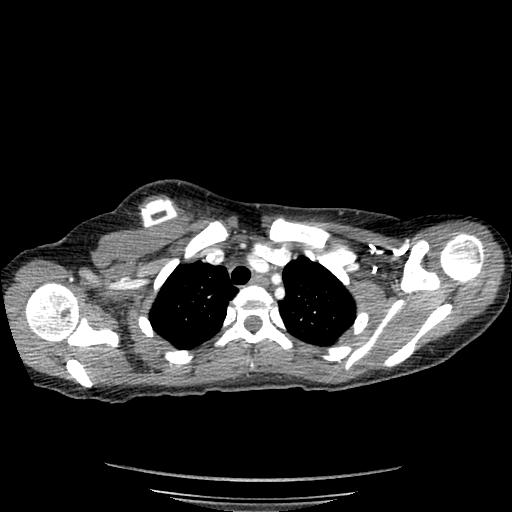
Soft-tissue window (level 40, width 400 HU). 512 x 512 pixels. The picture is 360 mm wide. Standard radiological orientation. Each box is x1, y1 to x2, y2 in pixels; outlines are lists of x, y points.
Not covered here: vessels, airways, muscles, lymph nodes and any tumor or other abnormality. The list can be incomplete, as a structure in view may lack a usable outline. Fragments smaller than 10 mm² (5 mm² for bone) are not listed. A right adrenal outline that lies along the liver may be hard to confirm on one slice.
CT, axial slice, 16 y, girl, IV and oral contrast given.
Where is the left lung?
Outline [300, 255, 326, 268, 348, 290, 355, 302, 353, 323, 328, 346, 312, 345, 294, 337, 287, 331, 280, 315, 278, 303, 285, 294, 282, 270].
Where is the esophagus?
At x1=250 y1=275 x2=269 y2=285.
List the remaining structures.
Spinal canal: x1=245 y1=316 x2=261 y2=332
Right lung: outline [196, 262, 222, 266, 237, 290, 227, 302, 219, 329, 193, 347, 181, 348, 152, 326, 150, 312, 169, 276, 179, 266]
Right breast: outline [165, 179, 182, 180, 195, 184, 207, 190, 209, 194, 199, 199, 157, 206, 137, 214, 122, 214, 116, 211, 119, 204, 137, 189, 152, 182]
Skeleton: outline [45, 284, 58, 284, 67, 288, 77, 300, 79, 317, 84, 318, 94, 330, 108, 329, 114, 332, 117, 335, 117, 344, 111, 346, 99, 343, 88, 348, 80, 348, 71, 345, 66, 338, 51, 341, 39, 336, 28, 323, 26, 305, 32, 294]; outline [69, 360, 76, 360, 82, 365, 87, 372, 91, 382, 89, 386, 81, 384, 70, 375, 66, 367]; x1=139 y1=316 x2=152 y2=337; outline [172, 260, 177, 260, 178, 263, 163, 282, 157, 288, 155, 288, 154, 281, 156, 277, 161, 270]; x1=166 y1=350 x2=190 y2=365; outline [212, 222, 218, 222, 224, 227, 226, 231, 225, 236, 222, 239, 212, 241, 205, 246, 198, 247, 190, 255, 188, 255, 186, 253, 186, 249, 192, 239]; outline [248, 286, 259, 286, 263, 288, 269, 295, 270, 303, 268, 305, 258, 299, 248, 299, 238, 308, 248, 311, 267, 310, 270, 307, 275, 307, 282, 322, 282, 326, 278, 329, 289, 340, 291, 343, 290, 347, 285, 349, 277, 342, 269, 339, 247, 341, 243, 338, 237, 338, 223, 345, 217, 343, 224, 334, 224, 321, 228, 309, 236, 306, 234, 299, 241, 290] with a hole [252, 314, 259, 316, 262, 320, 261, 327, 254, 334, 250, 333, 243, 324, 244, 320]; x1=270 y1=219 x2=327 y2=245; outline [329, 257, 339, 259, 339, 261, 334, 265, 337, 267, 341, 267, 343, 269, 349, 279, 347, 283, 344, 283, 322, 263]; outline [398, 300, 401, 300, 403, 302, 399, 310, 384, 325, 371, 347, 350, 366, 346, 367, 346, 362, 349, 357, 348, 355, 339, 360, 334, 361, 330, 361, 326, 358, 326, 356, 329, 354, 332, 348, 347, 346, 351, 354, 367, 343, 385, 318, 388, 310]; x1=354 y1=313 x2=367 y2=333; outline [444, 304, 448, 304, 451, 307, 450, 312, 445, 318, 418, 338, 414, 344, 412, 352, 406, 358, 393, 365, 388, 365, 386, 363, 387, 359, 403, 347, 418, 332, 436, 307]; outline [420, 241, 426, 242, 429, 248, 422, 256, 419, 264, 426, 271, 436, 275, 439, 280, 439, 286, 436, 289, 432, 290, 418, 289, 408, 292, 403, 290, 401, 287, 401, 282, 404, 274, 404, 267, 413, 247]; x1=440 y1=234 x2=483 y2=282
Outer skin contour: outline [164, 179, 190, 182, 243, 202, 304, 208, 352, 208, 404, 219, 432, 214, 477, 218, 492, 226, 510, 245, 510, 295, 494, 321, 443, 362, 407, 375, 348, 389, 324, 391, 292, 387, 211, 391, 198, 395, 146, 396, 109, 402, 69, 397, 42, 387, 31, 377, 16, 345, 1, 295, 1, 269, 21, 252, 58, 240, 82, 222, 111, 210, 137, 188]